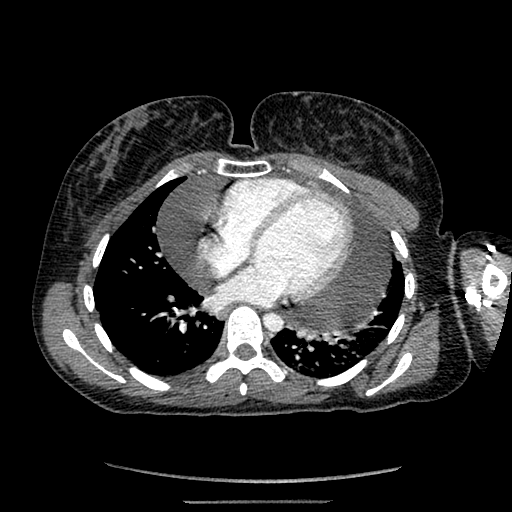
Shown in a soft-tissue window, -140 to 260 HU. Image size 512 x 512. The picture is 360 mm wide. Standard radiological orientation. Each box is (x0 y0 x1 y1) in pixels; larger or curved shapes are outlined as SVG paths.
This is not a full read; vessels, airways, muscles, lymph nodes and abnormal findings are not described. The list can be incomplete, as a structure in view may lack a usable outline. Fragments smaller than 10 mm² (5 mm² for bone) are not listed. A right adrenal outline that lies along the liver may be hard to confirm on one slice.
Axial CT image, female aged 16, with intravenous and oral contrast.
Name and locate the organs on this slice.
Right breast: outline M194 95L217 98L228 107L233 119L228 145L220 149L191 151L166 162L103 217L84 246L76 249L63 246L54 230L55 204L70 165L87 142L107 124L139 106L165 98Z; area 63.4 cm²
Right lung: outline M173 180L178 183L161 202L151 226L158 248L153 253L156 258L153 262L158 265L161 260L165 261L201 299L183 307L172 293H168L165 300L169 308L158 311L148 320L163 318L166 333L176 327L185 334L189 320L196 329L206 330L208 325L204 319L209 317L221 324V332L215 347L203 360L158 369L150 356L133 357L113 343L96 307L94 286L112 237L153 192Z; area 55.2 cm²
Heart: outline M270 176L306 180L326 188L347 206L354 223L349 255L336 276L312 297L275 307L256 305L225 292L206 271L197 248L200 218L218 190L237 180Z; area 81.1 cm²
Esophagus: (220 301 239 315)
Vertebral canal: (235 344 253 360)
Left breast: outline M290 90L355 98L403 123L420 140L431 158L443 196L440 215L423 218L389 184L328 159L303 152L266 153L258 149L251 136V119L256 106L269 94Z; area 61.8 cm²
Left lung: outline M394 261L399 262L403 270V299L386 336L372 351L345 370L321 378L300 373L279 358L270 341L285 328L305 340L324 341L329 344L343 339L350 340L365 328L378 313L377 308L386 294Z; area 23.5 cm²
Bone: outline M65 329H69L75 335L80 346L88 356L102 366L104 369L121 376L125 381L119 382L114 379L94 365L80 351L71 348L64 341L62 335Z; (83 285 93 311); outline M106 234L108 236L107 243L98 264L94 266L92 264V259L96 248Z; outline M96 324H98L107 335L112 347L111 351H108L104 347L96 335L94 327Z; outline M133 367L163 382L168 386V388L166 390H154L149 388L139 382L130 373V369Z; (157 170 177 185); outline M243 307L250 308L259 320V329L263 336L260 344L262 357L273 362L282 371H285L284 377L280 382H275L260 367H255L245 374L239 369L232 367L228 368L213 382H210L206 378L207 372L213 365L229 357L231 353L227 348V321L235 310Z with a hole M244 342L248 343L257 352L254 357L248 360H241L231 353Z; (217 158 271 177); (239 383 247 394); outline M324 169L339 180L347 188L348 191L345 192L330 181L319 177L318 176Z; outline M362 360H365V365L360 371L346 382L334 386H323L318 383L321 380L341 374Z; outline M406 352L411 354L412 360L403 373L371 395H367L366 392L369 389L380 385L394 372L398 362Z; outline M401 315H403L404 317L402 328L395 339L388 343L387 339L390 330L398 317Z; outline M392 231H395L403 240L407 249L406 257H404L396 247L391 236Z; (405 273 414 298); (481 264 508 295)
Body surface (skin): outline M300 90L355 98L399 120L419 139L434 163L441 184L444 226L456 234L485 231L510 238V296L486 362L444 397L376 411L340 409L241 416L116 413L79 394L50 367L40 350L32 324V296L46 227L62 179L75 156L93 135L116 117L148 102L175 96L204 95L221 101L231 114L235 137L242 142L250 134L252 115L263 97L274 91Z